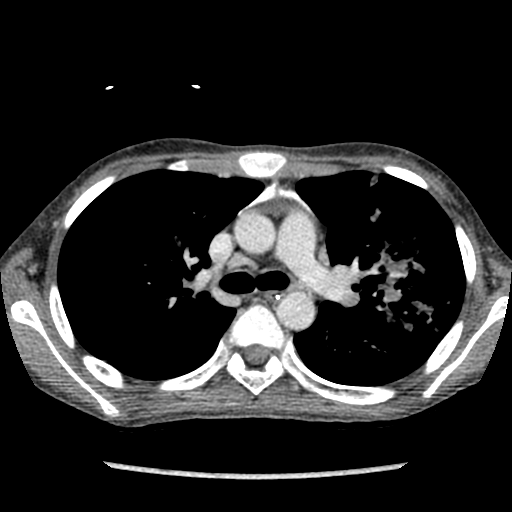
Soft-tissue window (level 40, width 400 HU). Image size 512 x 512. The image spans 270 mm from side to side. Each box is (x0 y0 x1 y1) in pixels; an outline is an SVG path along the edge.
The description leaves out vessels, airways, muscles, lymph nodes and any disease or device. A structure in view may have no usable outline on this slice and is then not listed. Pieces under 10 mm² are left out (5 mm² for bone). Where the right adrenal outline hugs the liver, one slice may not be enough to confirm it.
Axial CT, 12 y, male, with intravenous contrast.
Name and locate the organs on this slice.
| Label | Position |
|---|---|
| Right lung | outline M153 170L196 172L224 180L245 178L262 185L255 197L213 235L207 246L209 263L206 267L194 272L192 269L200 258L190 254L188 245L183 247L181 259L193 275L189 279L182 276L181 287L189 290V296L195 300L201 292H206L211 301L232 308L235 314L213 352L200 365L164 379L129 375L108 359L91 353L72 329L58 286L60 251L76 219L111 186Z with a hole M176 234L182 241L181 248L173 242Z with a hole M167 295L178 296L170 310L165 308Z; area 77.8 cm² |
| Thymus | outline M277 181L284 187L294 190L308 206L313 215H311L299 204L289 199L279 197L254 205L244 210L238 216L236 215L256 198L268 185Z; area 2.1 cm² |
| Vertebral canal | (245 345 267 363) |
| Esophagus | (263 290 285 303) |
| Left lung | outline M356 171L371 174L367 181L369 188L377 184L381 174H386L424 190L453 227L465 278L457 316L427 358L402 377L378 385L331 381L315 373L304 362L294 343V337L316 320L323 302H334L344 308L356 306L362 289L356 290L355 286L368 276L384 278L370 295L375 300L373 307L383 313L385 321L388 324L399 322L407 332L414 328V324L403 317L409 312L404 309L396 314L391 305L402 299L404 281L411 271L426 272L414 258L420 252L414 244L416 236L399 241L401 247L408 244L413 255L396 258L399 253L389 250L392 244L381 239V248L376 252L378 256L368 267L360 266L358 254L348 263L332 264L326 246L328 227L296 189L297 184L306 178Z with a hole M376 207L382 213L372 223L369 217Z with a hole M413 299L434 305L430 324L425 323L424 314L417 316L413 313L415 309L410 303Z; area 61.9 cm² |
| Bone | outline M22 300L29 302L33 306L48 339L62 359L86 384L117 410L116 414H110L104 411L97 399L83 387L61 364L52 352L45 338L35 328L30 325L18 322L12 317L11 306L14 303Z; outline M53 287H55L57 290L63 311L71 330L73 339V345L71 347L63 340L60 335L50 311L49 298L50 292Z; outline M108 177L113 178L110 184L89 202L71 223L68 226H66V215L76 200L94 184Z; outline M86 356L100 360L114 368L120 375L121 386L114 387L107 385L96 378L84 363L83 359Z; outline M221 341L230 357L235 353L239 355L246 371L264 372L266 364L273 356L281 361L286 344L290 341L296 357L320 378L339 385L379 388L393 393L387 399L376 403L341 402L324 397L303 385L283 365L282 372L255 394L234 377L226 364L201 384L190 389H162L161 386L165 382L188 374L206 363L214 355Z; (170 161 187 169); outline M255 306L266 309L275 320L283 337V341L279 347L268 346L258 342L240 345L235 340H230L236 322L244 313Z; outline M252 153L278 154L285 161L271 175L253 176L248 174L239 162L242 156Z; outline M388 166L406 169L416 174L425 182L426 187H422L387 172L385 168Z; outline M502 296L507 297L506 303L501 307L503 309L504 308V313L502 316L490 324L482 332L461 362L441 381L435 390L428 397L425 396L424 392L430 387L442 371L460 356L471 338L486 321L494 303Z; outline M460 322L462 328L460 336L454 348L446 359L437 368L428 372L426 369L429 358L445 336L456 324Z; outline M458 227L463 231L469 240L474 252L476 263L475 273L470 281L464 269L462 254L456 235V229Z |
| Body surface (skin) | outline M162 138L282 146L373 142L408 150L434 164L458 186L490 234L511 258L510 303L480 376L464 390L424 411L396 420L369 423L200 419L121 427L74 409L45 393L24 364L1 301V251L91 164L127 146Z |